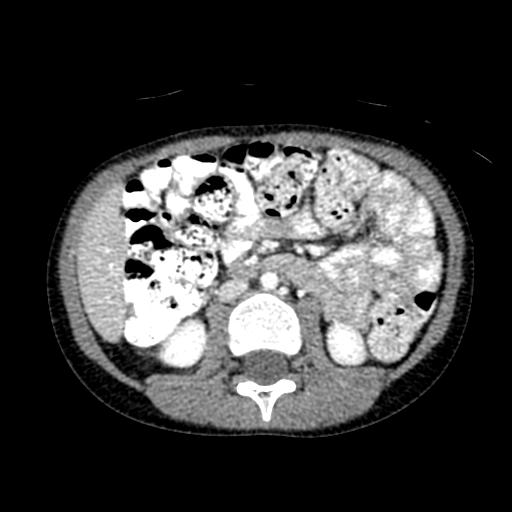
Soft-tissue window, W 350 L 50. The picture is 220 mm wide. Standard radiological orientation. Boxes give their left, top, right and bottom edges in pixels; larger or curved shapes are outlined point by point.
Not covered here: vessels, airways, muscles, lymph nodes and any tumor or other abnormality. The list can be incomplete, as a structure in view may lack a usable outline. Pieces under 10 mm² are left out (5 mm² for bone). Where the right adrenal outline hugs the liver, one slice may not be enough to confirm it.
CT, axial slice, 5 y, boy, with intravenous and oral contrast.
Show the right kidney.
Outline (189, 318) (200, 320) (205, 327) (206, 342) (203, 353) (197, 362) (190, 367) (171, 367) (166, 365) (160, 359) (161, 348) (169, 335) (183, 321); 3.2 cm².
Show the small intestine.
Outline (195, 151) (211, 152) (224, 163) (243, 168) (252, 185) (253, 201) (265, 217) (271, 220) (289, 218) (309, 198) (315, 221) (328, 231) (335, 231) (358, 217) (365, 197) (382, 182) (385, 169) (399, 173) (425, 197) (433, 210) (436, 246) (443, 259) (439, 287) (371, 288) (365, 297) (367, 327) (364, 331) (346, 321) (327, 321) (318, 300) (306, 290) (285, 282) (274, 268) (264, 269) (249, 279) (234, 275) (226, 268) (221, 245) (232, 219) (235, 201) (229, 181) (220, 172) (210, 173) (199, 180) (183, 217) (172, 230) (167, 232) (156, 221) (147, 221) (125, 237) (122, 217) (125, 181) (157, 158); 45.2 cm².
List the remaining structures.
- Liver: outline (118, 187) (122, 238) (119, 277) (123, 310) (119, 339) (112, 342) (98, 333) (87, 315) (78, 282) (77, 256) (80, 232) (91, 206) (100, 196); 10.1 cm²
- Large intestine: outline (216, 174) (228, 183) (233, 208) (221, 233) (218, 275) (209, 299) (199, 311) (179, 320) (159, 342) (144, 347) (127, 342) (124, 338) (127, 304) (123, 262) (131, 233) (146, 224) (155, 224) (167, 235) (173, 232) (184, 220) (201, 181); outline (254, 139) (304, 145) (317, 151) (333, 147) (351, 148) (380, 165) (381, 179) (362, 198) (355, 217) (334, 229) (318, 222) (312, 188) (303, 194) (294, 213) (272, 218) (259, 208) (248, 171) (242, 165) (229, 163) (220, 157) (221, 151) (230, 144); outline (418, 287) (427, 287) (438, 293) (439, 299) (435, 310) (404, 357) (392, 364) (383, 363) (372, 354) (368, 344) (367, 332) (370, 319) (367, 299) (373, 290) (395, 291); 44.8 cm²
- Left kidney: outline (334, 322) (347, 324) (360, 332) (366, 347) (366, 359) (362, 363) (356, 365) (347, 365) (336, 362) (332, 359) (326, 344) (326, 331) (328, 327); 2.6 cm²
- Bones: outline (256, 294) (275, 297) (293, 310) (299, 326) (300, 340) (299, 348) (295, 353) (288, 354) (267, 347) (251, 349) (239, 355) (232, 351) (231, 335) (228, 331) (230, 316) (239, 304); outline (281, 379) (292, 381) (295, 384) (295, 388) (290, 392) (284, 392) (276, 398) (271, 409) (270, 418) (266, 421) (262, 417) (262, 411) (259, 405) (251, 397) (247, 395) (242, 395) (237, 390) (237, 386) (240, 382) (252, 381) (258, 385) (267, 386) (274, 384)
- Skin surface: outline (276, 123) (324, 125) (387, 138) (416, 150) (445, 176) (467, 218) (474, 249) (471, 308) (452, 359) (434, 384) (405, 408) (366, 427) (330, 436) (195, 435) (146, 425) (116, 412) (96, 398) (74, 374) (58, 345) (50, 320) (47, 259) (56, 224) (68, 197) (94, 167) (134, 146) (201, 127)